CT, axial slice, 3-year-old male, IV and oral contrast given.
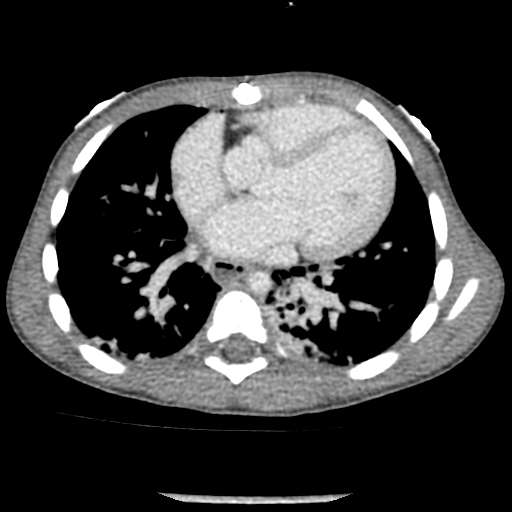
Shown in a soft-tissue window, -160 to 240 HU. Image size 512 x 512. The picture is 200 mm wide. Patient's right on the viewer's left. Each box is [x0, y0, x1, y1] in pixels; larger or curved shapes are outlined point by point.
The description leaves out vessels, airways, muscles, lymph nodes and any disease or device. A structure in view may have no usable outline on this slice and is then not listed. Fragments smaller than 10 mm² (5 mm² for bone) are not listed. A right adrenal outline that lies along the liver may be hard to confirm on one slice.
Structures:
| Label | Position |
|---|---|
| Spinal canal | [222, 335, 251, 361] |
| Right lung | outline 171,106 203,110 176,138 169,155 171,190 163,198 174,204 185,224 181,239 183,245 162,259 138,288 137,293 146,303 135,309 131,316 135,321 150,316 163,328 167,314 177,304 168,281 186,264 199,267 202,276 207,276 216,289 204,321 179,348 168,353 140,349 130,353 121,348 116,337 88,333 76,322 58,279 57,233 80,176 105,141 129,120 with a hole 156,177 157,197 153,201 120,188 122,183 136,183 142,190 with a hole 130,249 134,249 140,259 149,260 152,266 134,274 128,284 121,284 119,278 122,273 111,263 111,257 116,253 125,254; about 34.9 cm² on this slice |
| Left lung | outline 396,153 409,167 427,205 433,234 433,277 425,300 412,321 388,345 357,360 353,353 341,353 337,345 318,343 313,339 312,331 325,321 332,333 338,333 340,318 351,311 372,314 380,323 381,314 396,305 393,302 375,305 355,295 343,297 334,288 338,274 355,258 366,258 370,245 377,247 371,258 373,262 379,260 384,252 391,254 394,241 380,241 377,237 396,199; about 16.2 cm² on this slice |
| Heart | outline 304,100 326,101 348,108 372,123 384,136 395,167 395,183 391,205 382,223 359,249 322,261 272,266 207,251 190,232 174,195 170,159 177,140 195,121 215,109; about 46.9 cm² on this slice |
| Esophagus | [209, 258, 250, 284]; about 1.3 cm² on this slice |
| Skeleton | [42, 245, 57, 281]; [49, 294, 69, 331]; [51, 189, 67, 224]; outline 108,126 111,126 110,129 91,157 78,171 73,171 72,168 76,158 86,144 99,131; outline 85,344 94,347 121,364 124,367 123,371 120,373 108,373 98,369 83,356 79,347; outline 211,356 218,358 228,365 250,363 254,359 259,357 263,358 266,364 261,369 252,372 239,382 234,383 225,374 214,369 205,362 205,360; [207, 291, 266, 342]; [232, 82, 261, 104]; outline 388,352 393,352 397,354 397,357 393,363 383,371 371,377 363,379 355,379 350,376 349,372 353,368 363,362; outline 363,99 375,108 399,136 410,155 410,162 398,147 367,116 356,109 356,106; [411, 303, 438, 341]; [429, 193, 447, 247]; [434, 259, 452, 300]; [447, 279, 477, 319] |
| Outer skin contour | outline 282,71 326,72 360,82 405,109 430,134 463,213 492,252 505,281 505,294 497,317 477,347 449,370 417,385 356,405 288,418 211,415 137,401 72,379 35,356 14,331 2,304 1,293 48,168 76,125 106,100 155,82 191,76 |